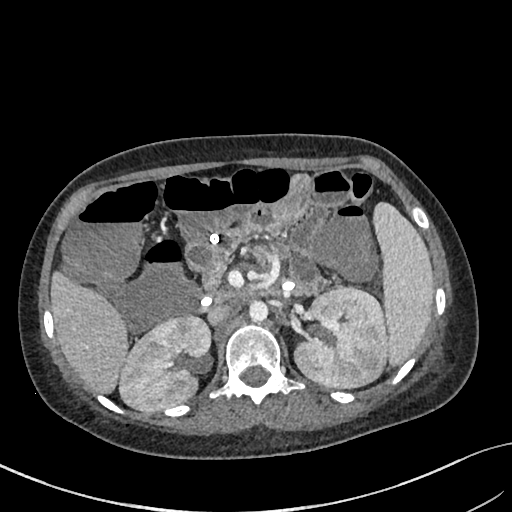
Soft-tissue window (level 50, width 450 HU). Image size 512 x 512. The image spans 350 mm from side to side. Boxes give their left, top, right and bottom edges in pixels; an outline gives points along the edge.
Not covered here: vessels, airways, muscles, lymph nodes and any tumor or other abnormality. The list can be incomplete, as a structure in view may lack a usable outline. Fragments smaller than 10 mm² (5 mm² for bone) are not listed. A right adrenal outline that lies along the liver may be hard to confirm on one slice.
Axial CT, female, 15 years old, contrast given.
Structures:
- Liver: outline (55, 271) (100, 294) (123, 321) (127, 354) (115, 384) (107, 394) (90, 388) (62, 351) (51, 303) (51, 279)
- Large intestine: outline (243, 166) (287, 170) (290, 176) (287, 193) (276, 201) (258, 204) (243, 221) (213, 229) (202, 243) (186, 241) (176, 215) (161, 204) (143, 221) (143, 252) (165, 237) (180, 244) (186, 276) (201, 290) (195, 313) (175, 315) (142, 333) (131, 334) (119, 311) (106, 297) (74, 281) (62, 271) (60, 249) (64, 235) (78, 210) (96, 194) (122, 184) (169, 175) (222, 178); outline (349, 204) (358, 206) (363, 212) (371, 229) (377, 258) (378, 268) (375, 276) (370, 281) (359, 284) (350, 283) (340, 272) (318, 266) (312, 257) (309, 245) (313, 230) (337, 210)
- Right kidney: outline (186, 315) (195, 316) (206, 324) (210, 333) (208, 348) (203, 355) (195, 358) (179, 353) (167, 362) (166, 367) (193, 376) (197, 382) (195, 392) (183, 403) (158, 411) (143, 411) (127, 405) (120, 396) (119, 379) (128, 354) (156, 325)
- Small intestine: outline (326, 169) (338, 169) (347, 176) (353, 172) (369, 173) (374, 180) (374, 189) (362, 204) (349, 202) (337, 207) (310, 231) (307, 239) (309, 254) (324, 280) (318, 294) (294, 297) (292, 292) (298, 289) (299, 284) (293, 277) (280, 274) (279, 254) (276, 251) (268, 256) (264, 270) (251, 252) (256, 244) (284, 240) (289, 225) (274, 233) (260, 232) (249, 236) (229, 260) (217, 288) (204, 290) (201, 275) (186, 263) (186, 244) (204, 244) (211, 232) (245, 222) (257, 206) (279, 202) (289, 193) (294, 174) (307, 172) (312, 175)
- Duodenum: outline (285, 277) (291, 278) (295, 281) (297, 284) (296, 289) (287, 290) (277, 296) (257, 297) (238, 305) (222, 302) (216, 304) (206, 312) (201, 313) (198, 311) (199, 299) (206, 293) (215, 291) (224, 286) (229, 286) (237, 291) (267, 289) (278, 280)
- Spinal canal: outline (250, 367) (262, 367) (269, 370) (270, 375) (268, 379) (263, 384) (255, 387) (245, 384) (241, 380) (239, 373)
- Left kidney: outline (346, 287) (365, 292) (379, 303) (385, 328) (386, 358) (383, 369) (371, 382) (340, 388) (310, 379) (297, 365) (294, 350) (304, 341) (332, 348) (336, 345) (334, 335) (314, 318) (311, 305) (321, 294)
- Spleen: outline (378, 202) (395, 207) (419, 234) (429, 253) (433, 272) (433, 303) (427, 329) (411, 354) (393, 367) (388, 363) (383, 262) (372, 217)
- Bones: left=44, top=311, right=53, bottom=337; left=98, top=396, right=122, bottom=412; left=165, top=405, right=189, bottom=416; outline (251, 325) (266, 329) (275, 339) (279, 348) (280, 371) (286, 378) (287, 386) (298, 384) (304, 386) (293, 388) (286, 393) (280, 389) (276, 392) (270, 392) (259, 403) (255, 403) (249, 395) (243, 393) (239, 396) (232, 393) (229, 397) (225, 393) (220, 393) (215, 397) (210, 397) (211, 393) (222, 392) (227, 383) (226, 350) (230, 338) (240, 328) with a hole (257, 363) (271, 373) (268, 380) (258, 388) (246, 385) (238, 377) (239, 373) (248, 365); left=331, top=392, right=353, bottom=403; left=393, top=359, right=414, bottom=383; outline (415, 208) (420, 209) (424, 213) (428, 221) (427, 227) (420, 226) (414, 219) (413, 210); left=436, top=289, right=445, bottom=313
- Skin surface: outline (241, 134) (331, 134) (368, 140) (395, 155) (435, 196) (451, 220) (467, 257) (475, 288) (479, 328) (471, 371) (461, 388) (445, 404) (415, 419) (313, 451) (246, 459) (177, 459) (139, 453) (104, 441) (61, 417) (43, 400) (30, 377) (22, 352) (18, 292) (26, 252) (50, 204) (77, 175) (114, 154) (164, 140)